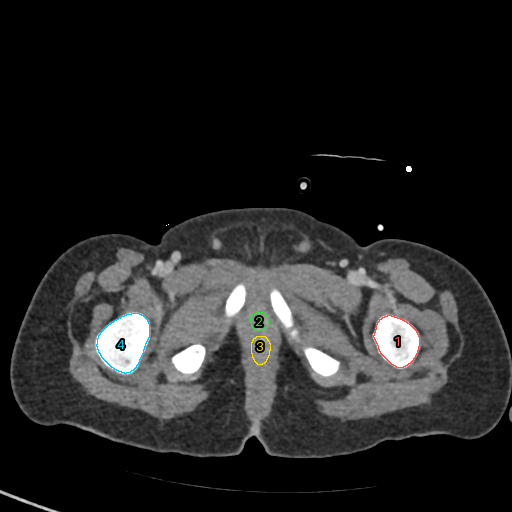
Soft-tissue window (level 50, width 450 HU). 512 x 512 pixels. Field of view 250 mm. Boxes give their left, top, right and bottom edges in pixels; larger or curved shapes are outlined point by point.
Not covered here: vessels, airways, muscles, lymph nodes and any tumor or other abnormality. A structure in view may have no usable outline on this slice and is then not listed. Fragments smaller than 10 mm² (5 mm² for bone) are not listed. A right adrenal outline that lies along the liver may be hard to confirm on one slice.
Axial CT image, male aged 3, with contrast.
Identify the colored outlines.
1: left proximal femur
2: prostate
3: rectum
4: right proximal femur
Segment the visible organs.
- Rectum: left=251, top=336, right=270, bottom=364
- Prostate: left=250, top=312, right=268, bottom=330
- Right proximal femur: left=96, top=313, right=149, bottom=373
- Left proximal femur: left=373, top=315, right=419, bottom=367
- Other bones: left=173, top=344, right=204, bottom=373; left=226, top=286, right=245, bottom=314; outline (275, 291) (281, 296) (290, 311) (291, 323) (288, 326) (282, 322) (272, 306) (271, 294); left=306, top=348, right=338, bottom=375
- Skin surface: outline (234, 208) (297, 210) (358, 240) (407, 240) (438, 250) (464, 266) (485, 291) (510, 336) (510, 417) (476, 437) (411, 437) (332, 457) (282, 457) (258, 445) (219, 457) (196, 457) (140, 449) (66, 425) (47, 425) (30, 418) (22, 410) (10, 380) (16, 337) (40, 281) (69, 248) (105, 234) (123, 234) (149, 241) (196, 216)